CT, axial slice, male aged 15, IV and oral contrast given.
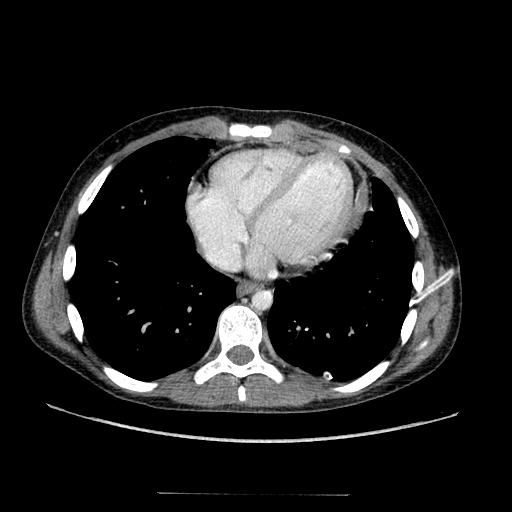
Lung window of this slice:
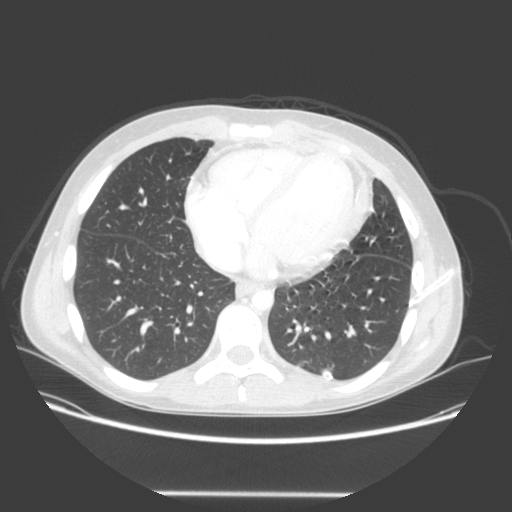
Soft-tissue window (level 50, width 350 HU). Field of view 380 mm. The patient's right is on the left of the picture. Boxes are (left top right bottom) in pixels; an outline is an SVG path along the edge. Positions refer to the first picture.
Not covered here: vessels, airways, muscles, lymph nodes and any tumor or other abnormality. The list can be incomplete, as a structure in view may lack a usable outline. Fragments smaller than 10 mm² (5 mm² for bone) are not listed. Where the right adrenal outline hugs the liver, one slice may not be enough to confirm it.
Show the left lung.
Outline M375 179L380 180L391 193L411 241L413 263L407 310L393 346L360 375L336 379L328 369L320 374L311 373L287 361L272 344L268 315L274 304V291L280 284L291 286L312 277L348 247L374 210L372 182Z with a hole M293 319L302 326L305 324L309 329L306 332L302 331L296 337Z with a hole M350 326L356 333L348 338L345 332Z; area 89.2 cm².
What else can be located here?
Vertebral canal: outline M239 344L248 347L253 353V358L243 365L231 361L226 355L227 351L230 348Z
Right lung: outline M181 136L213 143L189 177L183 202L184 221L199 257L235 284V298L219 312L211 340L198 359L154 379H137L111 365L88 340L72 290L76 273V239L86 211L106 179L124 159L149 144Z with a hole M132 307L137 309L127 316L125 313Z with a hole M145 320L152 324L142 335L139 328Z; area 142.6 cm²
Heart: outline M266 146H292L336 154L351 176L353 200L343 233L327 252L301 268L259 279L215 267L204 258L190 230L186 197L194 178L212 163L236 150Z; area 98.2 cm²
Esophagus: outline M242 281L254 283L257 286V288L252 293L243 296H238L236 293V288L237 285Z; area 1.4 cm²
Bone: outline M70 246L73 247L75 252V266L73 273L67 279H65L63 276V260L65 253Z; outline M69 305H72L76 309L81 320L83 330L80 340L76 336L69 321L67 313Z; outline M108 167L109 170L93 199L85 210L79 212L78 205L84 192L98 175Z; outline M105 368L115 370L134 380L145 383H154L156 385L147 391L131 390L122 387L114 382L105 372Z; outline M232 306H244L257 316L261 325V338L257 345L259 356L277 370L281 376L279 381L259 372L239 377L221 371L200 384L196 382L197 372L209 362L215 360L220 354L222 344L219 336V322L225 310Z with a hole M237 344L246 345L252 350L254 357L250 362L244 365H236L226 357L225 353Z; outline M237 124L247 126L251 129L256 126H264L269 128L271 132L267 136L233 135L230 132V128Z; (238 386 245 400); outline M384 362H387L388 364L383 372L372 382L362 388L351 392H344L336 389L355 381L379 364Z; (339 146 349 152); outline M399 198L408 206L415 218L418 225V232L416 236H414L410 232L404 221L400 210L398 199Z; outline M412 310H415L416 312L415 323L408 338L404 342H402V326L406 317Z; outline M417 262H419L422 265L424 272L423 285L419 292L412 282V273Z
Body surface (skin): outline M196 106L295 110L326 116L378 137L407 161L433 200L459 264V328L450 351L434 370L392 395L321 413H186L152 409L116 399L65 368L32 341L22 318L24 288L46 226L73 173L101 142L128 124L159 112Z